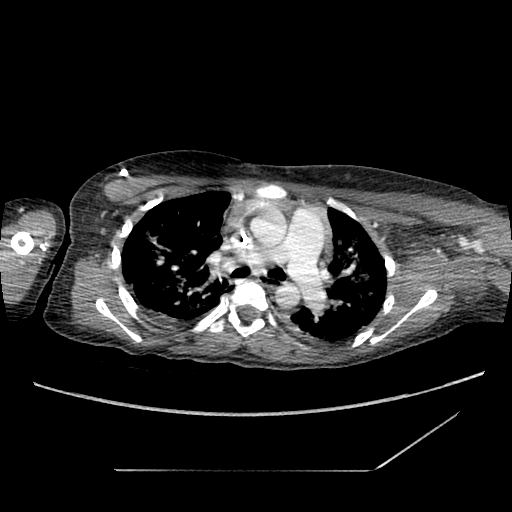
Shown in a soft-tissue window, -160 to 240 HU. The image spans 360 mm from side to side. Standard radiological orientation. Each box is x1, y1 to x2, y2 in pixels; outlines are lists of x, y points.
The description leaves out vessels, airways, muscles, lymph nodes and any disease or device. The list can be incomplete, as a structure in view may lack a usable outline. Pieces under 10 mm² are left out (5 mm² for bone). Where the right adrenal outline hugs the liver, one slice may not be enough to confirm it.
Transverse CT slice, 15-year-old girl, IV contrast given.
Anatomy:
Spinal canal at x1=239 y1=305 x2=255 y2=320. Right lung at outline [207, 190, 221, 190, 230, 196, 223, 213, 221, 243, 204, 262, 208, 280, 224, 281, 230, 288, 219, 297, 215, 306, 201, 315, 188, 320, 178, 319, 138, 301, 122, 273, 122, 248, 146, 212, 166, 200]. The left lung is at outline [331, 208, 357, 222, 367, 233, 383, 260, 386, 278, 383, 301, 374, 317, 351, 335, 338, 340, 312, 335, 292, 319, 304, 307, 317, 322, 338, 303, 327, 292, 339, 277, 328, 269, 334, 249, 328, 217] with a hole [354, 260, 355, 269, 347, 276, 340, 276, 340, 272]. Thymus: outline [248, 199, 256, 199, 258, 201, 257, 203, 249, 207, 234, 224, 228, 224, 228, 219, 234, 205]; outline [311, 206, 321, 206, 325, 209, 326, 218, 331, 230, 328, 235, 323, 220, 311, 208]. Esophagus at x1=256 y1=273 x2=282 y2=289. Bones at x1=10 y1=231 x2=34 y2=255; outline [100, 298, 103, 300, 111, 314, 127, 329, 139, 336, 141, 339, 140, 341, 136, 341, 133, 339, 117, 322, 104, 315, 97, 309, 95, 304, 96, 301]; x1=111 y1=246 x2=120 y2=268; x1=119 y1=220 x2=131 y2=237; outline [120, 287, 122, 287, 131, 296, 137, 306, 135, 309, 135, 317, 126, 309, 123, 304, 119, 296]; x1=141 y1=197 x2=161 y2=210; outline [222, 297, 227, 298, 228, 300, 227, 309, 212, 322, 215, 324, 220, 321, 222, 323, 222, 329, 220, 331, 211, 331, 209, 325, 201, 330, 195, 329, 199, 323, 220, 304]; outline [242, 280, 245, 282, 253, 282, 260, 286, 264, 292, 264, 297, 267, 304, 267, 307, 261, 310, 249, 303, 244, 303, 240, 305, 237, 304, 234, 307, 235, 313, 239, 320, 239, 325, 241, 327, 249, 327, 257, 319, 261, 319, 264, 323, 262, 327, 245, 336, 242, 335, 228, 319, 230, 313, 230, 305, 233, 303, 231, 297, 234, 294, 237, 285]; x1=257 y1=186 x2=285 y2=198; x1=269 y1=315 x2=275 y2=324; outline [330, 199, 348, 208, 354, 214, 355, 217, 352, 217, 344, 211, 329, 205, 328, 200]; x1=353 y1=329 x2=372 y2=346; x1=370 y1=332 x2=387 y2=343; x1=383 y1=296 x2=394 y2=313; x1=385 y1=256 x2=395 y2=275; outline [429, 289, 435, 290, 437, 294, 436, 298, 430, 304, 412, 312, 396, 327, 392, 329, 418, 303, 422, 296]. Skin surface at outline [174, 150, 213, 152, 273, 166, 345, 164, 380, 168, 450, 184, 497, 204, 508, 213, 511, 231, 510, 296, 503, 314, 495, 321, 469, 323, 431, 341, 359, 365, 288, 371, 134, 355, 113, 347, 68, 339, 55, 332, 39, 311, 20, 319, 12, 317, 2, 299, 0, 282, 1, 217, 6, 207, 14, 200, 27, 197, 64, 207, 98, 172, 136, 156].